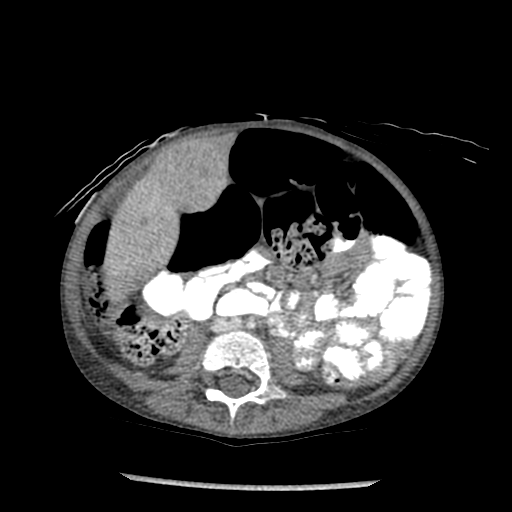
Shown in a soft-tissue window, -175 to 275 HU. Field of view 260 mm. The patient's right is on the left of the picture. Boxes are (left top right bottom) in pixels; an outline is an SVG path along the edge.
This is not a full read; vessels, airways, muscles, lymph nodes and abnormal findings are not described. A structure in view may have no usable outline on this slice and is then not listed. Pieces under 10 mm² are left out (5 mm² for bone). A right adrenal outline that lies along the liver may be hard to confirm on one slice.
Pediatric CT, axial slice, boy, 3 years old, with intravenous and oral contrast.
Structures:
Large intestine at outline M106 217L109 221L100 276L107 302L118 306L140 298L157 316L183 317L185 338L180 350L171 360L155 367L143 369L123 360L95 329L82 302L79 286L82 246L92 225Z; outline M251 127L308 134L339 145L368 161L393 184L409 205L419 227L417 239L409 245L394 237L373 235L365 229L352 239L339 233L318 265L295 270L284 265L267 241L261 238L235 259L188 272L170 271L168 265L181 236L182 216L204 213L215 206L230 186L234 145L241 132Z; outline M322 362H325L334 367L339 374L340 382L332 389H327L323 387L312 376L311 370L317 364Z. The liver is at outline M229 132L238 133L228 154L230 180L208 208L179 215L178 236L168 261L131 298L120 304L112 303L106 291L102 265L112 217L120 202L163 149L183 140Z. Small intestine: outline M364 235L404 245L425 259L430 268V298L423 328L399 350L394 368L375 381H351L327 360L302 370L289 366L282 359L281 347L260 314L214 315L204 319L191 317L186 309L163 314L154 309L144 295V286L163 272L176 274L183 286L198 272L239 260L259 245L267 247L287 272L306 274L322 264L339 239L355 240Z. Bones at outline M234 331L249 334L261 343L263 351L268 354L266 359L269 366V377L266 386L278 388L281 395L267 399L263 403L246 401L238 406L232 417L230 408L225 402L208 399L206 392L209 389H215L228 397L240 398L255 391L261 384V378L248 365L235 367L226 364L218 369L209 370L205 368L203 361L206 350L215 338Z. Skin surface: outline M272 121L304 126L358 147L416 207L437 244L444 281L441 321L429 355L409 384L378 408L338 425L295 435L227 438L160 423L133 413L88 381L66 342L60 308V278L80 209L117 168L171 130L216 122L256 125Z.